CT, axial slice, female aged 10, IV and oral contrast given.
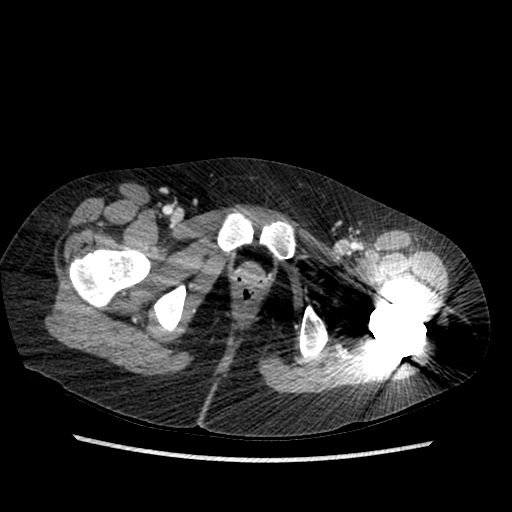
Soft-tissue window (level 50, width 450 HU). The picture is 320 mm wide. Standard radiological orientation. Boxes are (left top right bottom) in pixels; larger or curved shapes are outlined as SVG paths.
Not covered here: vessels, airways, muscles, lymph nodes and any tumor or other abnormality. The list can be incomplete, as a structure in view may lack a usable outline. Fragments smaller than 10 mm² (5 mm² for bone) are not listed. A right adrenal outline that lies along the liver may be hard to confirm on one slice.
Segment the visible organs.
| Structure | Location |
|---|---|
| Rectum | outline M245 285L253 287L255 295L250 303L246 307L242 308L240 306L238 299V291L242 286Z |
| Right proximal femur | outline M94 250H132L138 252L147 259L149 270L141 280L116 291L106 305H93L75 287L70 277V267L75 260Z |
| Other bones | outline M181 285L185 288V297L182 313L176 326L170 331L162 327L155 314L154 305L162 296Z; outline M235 213L242 215L250 222L253 230L252 238L250 242L242 243L226 251L219 246L218 236L228 216L230 214Z; outline M278 221L283 222L291 227L294 242L293 254L290 257L281 259L275 255L267 245L260 242V237L263 228Z; outline M308 306L321 321L327 335V340L320 351L318 358H313L305 361V358L300 350L299 337L304 313Z; outline M397 296H403L417 302L421 308V320L426 328V333L417 352L405 356L395 363H386L381 361L371 349L376 345L373 342L376 340L369 328V319L379 302L393 304V298Z |
| Skin surface | outline M228 157L272 160L317 172L426 224L448 238L473 267L489 313V341L472 374L456 387L383 419L319 435L246 439L138 421L82 399L30 369L20 354L1 297L0 257L31 212L61 186L89 174Z |